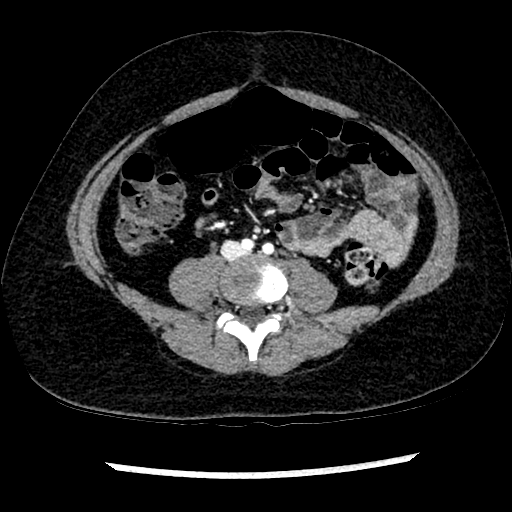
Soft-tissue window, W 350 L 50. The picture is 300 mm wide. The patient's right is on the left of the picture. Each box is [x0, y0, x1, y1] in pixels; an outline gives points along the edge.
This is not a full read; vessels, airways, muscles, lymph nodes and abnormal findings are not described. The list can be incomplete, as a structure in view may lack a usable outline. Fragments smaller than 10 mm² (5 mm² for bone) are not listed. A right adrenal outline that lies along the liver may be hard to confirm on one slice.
Axial CT image, 6 y, girl, with intravenous contrast.
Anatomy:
- Small intestine: [201, 187, 218, 206]; outline 315,107 373,128 407,157 421,177 415,240 409,255 395,270 389,268 384,257 371,244 360,239 349,239 328,257 319,258 286,249 272,232 274,223 312,212 321,205 341,208 340,220 353,215 366,201 364,183 356,171 343,171 324,183 318,183 309,176 282,177 276,183 280,190 297,191 305,196 295,210 287,213 276,211 272,200 256,199 252,191 241,191 232,183 231,174 238,165 258,162 279,148 297,146 314,127
- Large intestine: outline 138,151 147,153 159,171 171,171 178,175 185,184 187,196 183,203 185,217 182,222 158,242 133,255 119,246 114,224 120,169 125,159; outline 257,85 276,86 311,108 311,127 298,142 280,146 246,145 233,167 214,175 187,174 160,155 156,139 166,126 207,108 228,105 243,91; outline 351,241 364,242 370,246 378,253 386,266 386,272 383,279 372,290 354,287 348,284 344,279 343,251 345,246
- Bones: outline 226,312 233,316 230,320 231,321 235,320 239,322 246,326 251,332 254,332 259,324 263,323 268,319 271,319 275,314 279,315 280,318 278,320 278,329 276,331 270,331 264,336 257,350 256,359 250,360 247,346 238,337 224,331 223,326 218,326 218,319 222,314; outline 268,264 274,266 281,273 287,284 286,290 283,295 279,299 273,301 265,301 256,295 256,292 262,284 262,275 258,270 262,266
- Skin surface: outline 215,30 298,30 355,42 383,55 409,73 457,126 493,189 510,233 511,248 510,297 498,333 485,355 462,377 414,401 362,413 169,422 83,411 56,398 34,380 16,343 1,297 1,262 32,193 74,119 109,76 134,57 159,44